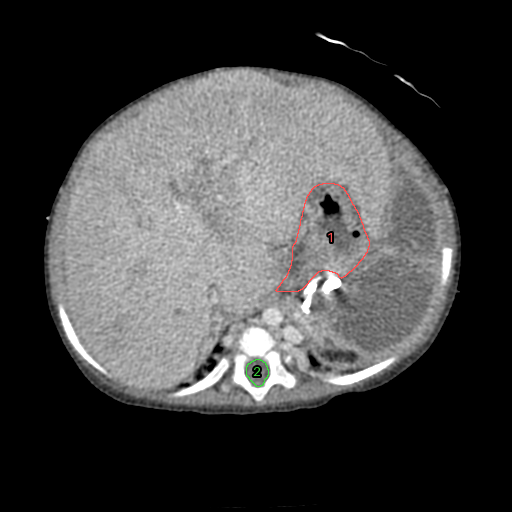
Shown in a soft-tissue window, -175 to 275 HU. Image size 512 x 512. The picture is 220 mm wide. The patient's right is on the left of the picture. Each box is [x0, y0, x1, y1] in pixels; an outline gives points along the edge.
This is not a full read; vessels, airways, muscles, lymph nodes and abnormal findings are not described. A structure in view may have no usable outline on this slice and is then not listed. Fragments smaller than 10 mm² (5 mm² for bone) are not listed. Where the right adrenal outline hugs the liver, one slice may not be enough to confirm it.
Axial CT image, boy under 2 years old, contrast-enhanced.
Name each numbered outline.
1: stomach
2: spinal canal
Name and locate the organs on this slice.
- Liver: outline 240,69 259,72 283,86 301,83 320,86 353,105 373,123 386,144 390,160 388,201 381,230 376,238 367,232 344,186 332,181 316,183 303,199 287,269 272,291 245,310 216,310 200,343 195,363 177,384 164,389 130,385 95,358 82,341 72,317 64,246 74,196 90,159 102,141 176,88 206,76
- Right adrenal gland: [198, 338, 213, 366]
- Spinal canal: [246, 359, 268, 386]
- Stomach: outline 322,183 338,184 348,194 369,240 367,252 341,278 334,272 322,270 298,291 276,291 291,264 292,246 306,197 314,186
- Spleen: outline 392,151 409,165 435,201 441,215 442,243 434,296 425,324 409,343 374,359 361,349 334,348 317,342 310,330 309,317 301,308 301,301 305,288 319,273 328,272 344,279 364,260 372,240 380,238 390,204
- Bones: outline 60,306 63,308 79,343 86,353 104,370 104,372 84,358 70,341 62,323 62,319 60,316; outline 222,359 225,359 228,365 215,382 193,393 175,395 176,393 186,388 189,388 205,378 219,364; outline 252,327 260,328 268,333 274,342 268,350 274,351 279,355 279,362 283,369 293,376 295,380 291,387 286,387 281,383 274,383 260,400 257,400 243,386 233,380 236,365 235,358 237,355 245,353 240,348 240,340 244,332 with a hole 248,355 263,356 269,363 270,376 260,388 253,387 244,375 243,365; outline 390,358 393,358 393,360 379,371 350,384 336,384 328,381 332,377 354,374; [442, 248, 451, 283]
- Skin surface: outline 232,66 276,68 339,83 371,103 417,146 442,179 457,214 461,255 455,296 439,332 423,354 398,375 371,389 306,409 273,413 205,414 131,405 107,395 83,374 56,329 44,279 44,242 50,210 78,150 109,116 163,84 205,70